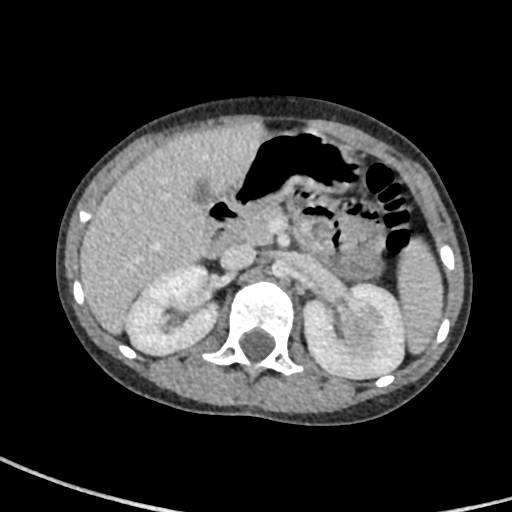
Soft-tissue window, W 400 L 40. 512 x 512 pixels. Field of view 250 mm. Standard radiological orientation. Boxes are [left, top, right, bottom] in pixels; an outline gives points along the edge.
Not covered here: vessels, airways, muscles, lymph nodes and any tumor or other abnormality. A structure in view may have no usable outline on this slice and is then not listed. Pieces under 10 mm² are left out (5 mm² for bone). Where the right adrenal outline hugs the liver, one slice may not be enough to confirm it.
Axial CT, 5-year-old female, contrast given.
Anatomy:
- Spinal canal: [242, 331, 271, 358]
- Liver: outline 242,124 258,124 265,130 236,180 220,194 216,194 213,180 206,173 195,175 189,184 189,201 204,213 206,219 200,257 161,274 145,285 131,301 120,332 110,332 90,307 80,267 82,244 98,206 131,169 157,149 184,136
- Gallbladder: [190, 175, 213, 208]
- Spleen: outline 414,239 420,240 433,257 441,282 442,294 441,312 436,329 427,345 417,353 412,353 408,346 398,276 401,255
- Stomach: outline 293,130 308,130 341,146 363,165 360,180 336,193 296,181 280,197 248,210 236,207 230,194 258,143 266,136
- Pancreas: outline 270,203 278,204 283,210 283,214 280,217 272,218 267,224 267,228 273,237 270,243 256,245 243,241 231,244 227,242 227,230 231,224 241,221 248,212
- Duodenum: outline 219,198 225,198 228,200 237,210 243,214 243,217 236,221 230,222 227,225 225,232 225,242 221,252 216,257 210,258 207,257 203,252 204,240 208,227 207,213 210,205
- Small intestine: outline 296,185 333,197 359,198 378,208 384,227 384,264 378,275 346,279 299,247 286,206 287,195
- Large intestine: outline 373,161 384,162 393,168 408,199 412,236 407,245 397,254 390,254 386,251 384,243 386,228 381,217 382,212 364,184 366,166
- Right kidney: outline 190,265 203,267 207,273 206,279 185,299 169,306 163,312 161,330 167,332 180,325 196,310 209,303 217,305 215,321 201,338 173,353 151,355 138,349 131,342 126,329 126,319 132,305 153,282 174,270
- Left kidney: outline 361,284 377,286 395,299 401,313 404,352 399,363 384,374 349,378 330,373 312,356 306,341 304,308 310,301 325,304 331,311 335,334 343,340 343,324 350,314 344,295 350,288
- Bones: [74, 283, 83, 302]; [121, 346, 134, 357]; outline 258,282 274,284 286,294 291,303 292,320 286,348 290,361 300,367 298,371 286,374 262,364 273,351 275,340 260,324 245,331 238,340 247,360 245,363 215,363 204,357 206,354 217,352 226,342 230,332 232,304 236,295 245,287; [378, 376, 392, 385]; [438, 321, 448, 340]; [441, 247, 453, 267]
- Skin surface: outline 265,94 334,102 391,127 413,143 432,164 461,221 472,274 471,304 463,335 444,367 420,392 379,417 343,425 300,425 258,417 195,413 158,403 126,388 95,362 78,339 62,306 56,282 58,233 66,206 89,169 131,132 170,112 220,98